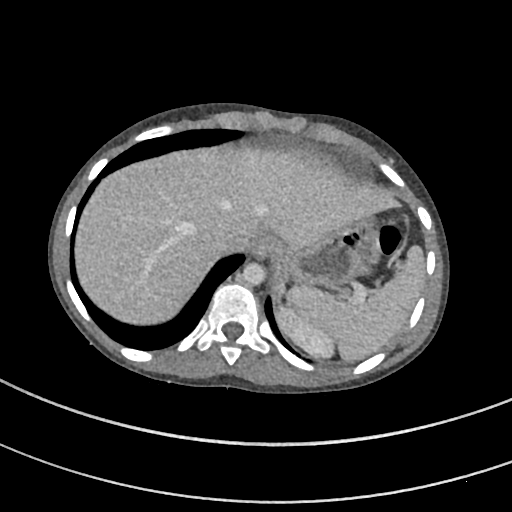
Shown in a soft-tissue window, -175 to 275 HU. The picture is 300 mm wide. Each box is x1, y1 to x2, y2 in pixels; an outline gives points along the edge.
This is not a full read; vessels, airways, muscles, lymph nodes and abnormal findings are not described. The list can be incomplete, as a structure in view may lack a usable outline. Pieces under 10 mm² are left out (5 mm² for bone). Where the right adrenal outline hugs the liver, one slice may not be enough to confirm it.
CT, axial slice, female aged 9, with contrast.
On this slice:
- Spinal canal: x1=223 y1=322 x2=243 y2=339
- Right lung: outline [237, 254, 242, 256, 242, 261, 213, 290, 207, 306, 195, 326, 178, 341, 157, 349, 129, 347, 113, 339, 92, 318, 76, 286, 77, 283, 87, 299, 116, 322, 137, 328, 151, 328, 172, 321, 192, 299, 210, 271, 221, 260]; x1=83 y1=185 x2=94 y2=203; outline [189, 130, 233, 130, 237, 131, 239, 135, 212, 145, 198, 145, 196, 147, 172, 149, 158, 155, 138, 159, 126, 165, 122, 165, 106, 175, 100, 176, 101, 172, 110, 162, 133, 146, 145, 140, 172, 136]; 19.3 cm²
- Left lung: x1=266 y1=300 x2=276 y2=331
- Heart: outline [278, 141, 303, 141, 321, 146, 330, 151, 337, 158, 341, 166, 336, 167, 305, 155, 278, 149, 271, 144, 272, 142]; 2.9 cm²
- Esophagus: outline [267, 236, 275, 237, 282, 242, 284, 246, 282, 254, 269, 252, 264, 258, 257, 257, 254, 254, 254, 249, 257, 241]; 1.7 cm²
- Liver: outline [226, 144, 257, 146, 317, 162, 383, 189, 401, 205, 362, 217, 298, 248, 290, 247, 275, 233, 263, 233, 246, 249, 227, 251, 217, 257, 180, 308, 161, 321, 128, 323, 101, 309, 80, 284, 75, 255, 80, 220, 99, 184, 114, 172, 146, 160]; 112.0 cm²
- Spleen: outline [415, 245, 421, 248, 424, 257, 423, 292, 400, 330, 368, 356, 356, 360, 342, 358, 334, 337, 288, 303, 287, 292, 295, 285, 324, 290, 347, 304, 362, 303, 402, 269, 409, 248]; 23.4 cm²
- Stomach: outline [371, 216, 377, 216, 371, 241, 355, 274, 348, 282, 325, 286, 295, 279, 288, 273, 286, 268, 288, 253, 295, 252]; 12.9 cm²
- Large intestine: outline [385, 222, 394, 223, 401, 228, 403, 236, 401, 243, 399, 247, 390, 256, 384, 256, 372, 272, 366, 275, 358, 276, 358, 272, 370, 250, 378, 228]; 4.1 cm²
- Left adrenal gland: x1=277 y1=284 x2=285 y2=304
- Left kidney: outline [281, 306, 284, 306, 323, 330, 333, 342, 333, 354, 326, 359, 320, 359, 310, 355, 297, 345, 283, 331, 278, 321, 278, 313]; 5.5 cm²
- Bones: x1=65 y1=207 x2=75 y2=235; outline [68, 281, 71, 283, 81, 303, 85, 308, 89, 319, 86, 319, 79, 312, 72, 301, 67, 289]; x1=88 y1=159 x2=107 y2=179; outline [123, 348, 146, 352, 151, 356, 151, 358, 146, 361, 131, 360, 121, 352]; x1=136 y1=126 x2=170 y2=140; outline [229, 285, 241, 286, 253, 296, 257, 313, 255, 330, 269, 346, 269, 349, 264, 353, 253, 349, 247, 344, 237, 343, 236, 340, 244, 332, 244, 327, 238, 321, 229, 320, 221, 326, 221, 331, 226, 338, 224, 341, 213, 340, 206, 349, 201, 350, 198, 347, 200, 339, 198, 337, 187, 349, 179, 350, 182, 341, 197, 327, 201, 320, 206, 321, 208, 319, 214, 304, 215, 294, 220, 288]; x1=221 y1=347 x2=240 y2=364; outline [263, 322, 267, 323, 272, 335, 282, 346, 296, 357, 310, 365, 312, 369, 302, 369, 290, 363, 280, 353, 277, 346, 270, 339, 260, 333, 260, 326]; outline [381, 353, 384, 355, 378, 364, 364, 372, 354, 373, 354, 370, 362, 362]; x1=381 y1=165 x2=403 y2=186; x1=410 y1=298 x2=423 y2=327; x1=418 y1=207 x2=431 y2=229; x1=427 y1=251 x2=434 y2=274
- Skin surface: outline [215, 102, 344, 118, 384, 140, 420, 179, 433, 201, 445, 234, 449, 284, 443, 315, 433, 337, 404, 366, 372, 383, 324, 393, 256, 393, 177, 385, 145, 377, 116, 363, 101, 352, 70, 318, 51, 280, 48, 241, 54, 214, 72, 180, 101, 147, 141, 120, 174, 108]